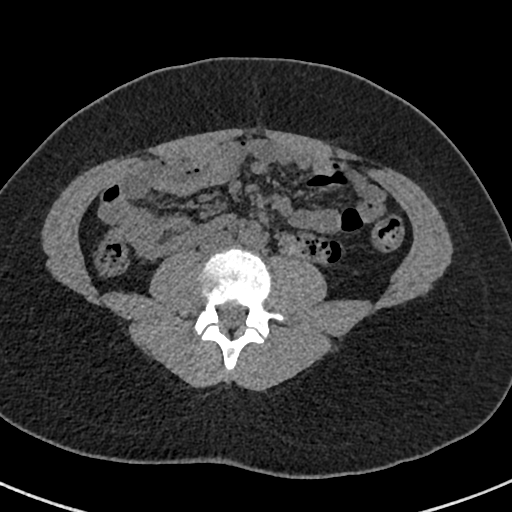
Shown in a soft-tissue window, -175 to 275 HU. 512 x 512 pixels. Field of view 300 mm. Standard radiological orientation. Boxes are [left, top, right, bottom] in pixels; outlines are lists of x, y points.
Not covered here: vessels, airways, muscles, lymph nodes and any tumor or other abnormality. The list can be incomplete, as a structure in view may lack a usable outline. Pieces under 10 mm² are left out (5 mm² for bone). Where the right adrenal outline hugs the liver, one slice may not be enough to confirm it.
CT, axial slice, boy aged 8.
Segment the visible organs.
Small intestine: outline 260,138 301,154 349,165 386,192 385,211 358,231 328,234 291,226 272,210 270,226 266,229 243,230 227,238 208,236 193,247 153,259 137,255 120,234 97,216 100,191 144,164 201,156 221,142
Large intestine: [93, 233, 130, 277]; [279, 231, 343, 266]; [369, 213, 404, 252]
Bones: outline 230,250 247,252 263,263 269,276 269,290 261,304 265,311 277,314 280,318 271,317 267,321 268,332 263,340 259,343 248,342 229,369 220,346 213,340 204,339 196,330 196,323 208,302 202,283 204,268 214,256 with a hole 228,299 234,299 249,309 246,330 235,340 229,340 216,325 214,307
Skin surface: outline 227,56 304,60 341,68 366,78 427,116 476,173 510,230 511,387 510,394 492,415 469,435 429,455 380,471 325,479 293,479 217,463 134,464 93,459 50,445 1,420 1,184 64,121 118,86 160,68